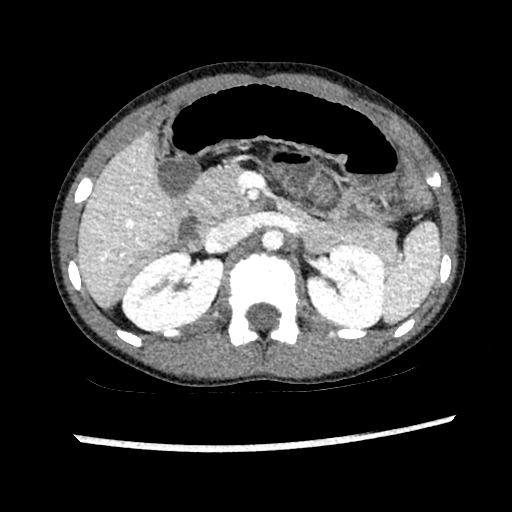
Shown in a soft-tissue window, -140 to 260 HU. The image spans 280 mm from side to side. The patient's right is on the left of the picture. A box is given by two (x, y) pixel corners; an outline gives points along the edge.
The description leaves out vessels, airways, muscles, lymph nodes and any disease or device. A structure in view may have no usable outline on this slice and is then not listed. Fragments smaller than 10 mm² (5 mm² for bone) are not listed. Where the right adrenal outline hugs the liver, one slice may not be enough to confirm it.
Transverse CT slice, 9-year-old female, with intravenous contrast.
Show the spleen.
Outline (424, 221) (433, 222) (439, 231) (440, 257) (435, 281) (422, 302) (410, 314) (387, 325) (382, 319) (386, 280) (404, 253) (406, 236).
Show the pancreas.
At (188, 165)-(252, 222); outline (278, 197) (327, 222) (362, 227) (385, 227) (393, 230) (397, 234) (398, 258) (396, 263) (386, 275) (386, 265) (380, 255) (372, 249) (355, 243) (336, 245) (318, 254) (310, 252) (304, 244) (300, 223) (277, 209) (275, 200).
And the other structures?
- Liver: outline (146, 131) (150, 134) (155, 180) (173, 201) (173, 220) (168, 233) (121, 272) (107, 310) (94, 300) (82, 275) (80, 223) (102, 169) (119, 151)
- Small intestine: outline (172, 227) (172, 242) (174, 248) (152, 259) (144, 265) (131, 278) (123, 290) (118, 302) (113, 306) (112, 301) (114, 293) (118, 281) (124, 271) (142, 254) (165, 238) (171, 232); outline (254, 81) (315, 92) (372, 117) (387, 133) (402, 161) (393, 189) (376, 196) (349, 191) (331, 217) (326, 218) (292, 202) (269, 181) (263, 167) (268, 154) (277, 145) (275, 142) (229, 145) (199, 157) (183, 155) (174, 149) (169, 138) (170, 125) (184, 104) (220, 88); (175, 197)-(185, 215)
- Right kidney: outline (173, 252) (185, 252) (191, 266) (206, 260) (220, 260) (223, 270) (217, 291) (207, 310) (194, 321) (164, 330) (144, 329) (124, 313) (124, 293) (140, 271) (158, 258)
- Large intestine: (151, 112)-(171, 159); outline (402, 152) (405, 153) (417, 166) (425, 185) (433, 197) (435, 203) (433, 207) (424, 210) (413, 210) (406, 205) (399, 182) (400, 176) (404, 169) (404, 160) (401, 153)
- Gallbladder: (156, 157)-(197, 198)
- Duodenum: (174, 202)-(209, 252)
- Spinal canal: (246, 302)-(279, 329)
- Left kidney: outline (347, 245) (359, 246) (375, 253) (384, 266) (381, 313) (379, 319) (367, 327) (346, 327) (326, 318) (315, 308) (308, 291) (308, 279) (311, 276) (322, 278) (336, 290) (341, 287) (351, 272) (332, 262) (329, 253) (334, 248)
- Stomach: (334, 192)-(397, 225)
- Bones: (68, 261)-(80, 289); (74, 178)-(92, 202); (117, 330)-(141, 346); (163, 329)-(178, 336); outline (252, 254) (275, 256) (285, 260) (293, 270) (298, 300) (294, 321) (298, 333) (292, 344) (272, 338) (271, 333) (279, 327) (281, 312) (273, 304) (264, 301) (253, 303) (244, 314) (248, 329) (257, 337) (239, 345) (234, 345) (230, 339) (230, 274) (240, 260) (245, 260); (337, 328)-(365, 338); (394, 319)-(414, 337); (426, 172)-(440, 186); (439, 255)-(450, 282)
- Skin surface: outline (236, 61) (312, 64) (368, 86) (400, 107) (428, 134) (453, 173) (461, 197) (466, 236) (465, 263) (457, 292) (439, 322) (421, 340) (372, 371) (350, 379) (315, 385) (271, 381) (218, 387) (179, 385) (148, 375) (98, 347) (77, 326) (61, 299) (50, 253) (52, 215) (62, 183) (80, 151) (114, 114) (143, 92) (188, 70)